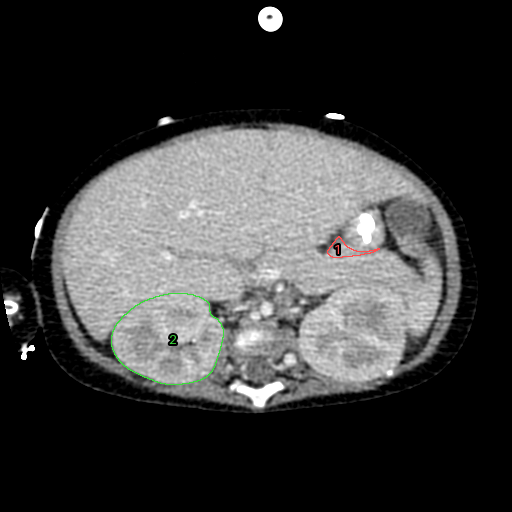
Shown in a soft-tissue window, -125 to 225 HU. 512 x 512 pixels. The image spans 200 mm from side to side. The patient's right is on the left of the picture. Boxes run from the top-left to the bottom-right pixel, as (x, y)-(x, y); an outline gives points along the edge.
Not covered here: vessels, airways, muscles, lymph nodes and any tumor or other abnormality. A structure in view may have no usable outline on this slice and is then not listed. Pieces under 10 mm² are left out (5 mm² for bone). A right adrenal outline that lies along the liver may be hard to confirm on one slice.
Transverse CT slice, girl under 2 years old, contrast-enhanced.
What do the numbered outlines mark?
1: small bowel
2: right kidney
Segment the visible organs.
- Liver: outline (239, 128) (290, 130) (354, 148) (402, 173) (429, 202) (424, 204) (400, 194) (360, 207) (323, 241) (298, 251) (276, 247) (261, 250) (247, 270) (244, 291) (238, 297) (212, 300) (183, 290) (157, 293) (127, 308) (113, 323) (104, 340) (93, 338) (70, 300) (60, 260) (66, 226) (82, 194) (103, 174) (140, 154) (189, 138)
- Right kidney: outline (168, 293) (187, 293) (203, 298) (223, 328) (215, 365) (200, 380) (182, 384) (154, 381) (124, 366) (112, 349) (112, 331) (121, 317) (140, 302)
- Vertebral canal: outline (253, 355) (268, 356) (272, 360) (274, 365) (274, 374) (269, 381) (265, 383) (253, 383) (248, 381) (244, 377) (242, 373) (242, 366) (245, 360)
- Pancreas: outline (312, 248) (319, 248) (330, 258) (358, 257) (389, 249) (414, 269) (420, 282) (419, 292) (406, 312) (401, 293) (382, 282) (353, 281) (320, 294) (307, 295) (278, 271) (258, 269) (255, 265) (258, 256) (266, 250) (302, 253)
- Left kidney: outline (355, 283) (381, 284) (400, 296) (405, 315) (405, 337) (396, 367) (373, 379) (352, 383) (328, 377) (311, 367) (299, 353) (298, 335) (302, 319) (311, 310) (323, 304) (334, 290)
- Small bowel: (327, 236)-(379, 257)
- Stomach: outline (371, 206) (376, 208) (382, 217) (384, 226) (383, 242) (380, 246) (372, 249) (354, 248) (344, 240) (342, 236) (342, 227) (356, 212)
- Large bowel: outline (400, 198) (414, 200) (427, 210) (431, 224) (427, 240) (436, 251) (438, 259) (417, 259) (405, 254) (399, 248) (386, 223) (384, 211) (388, 204)
- Spleen: outline (427, 261) (436, 262) (441, 270) (439, 302) (434, 317) (424, 334) (420, 337) (412, 337) (407, 332) (406, 317) (421, 292) (423, 283) (423, 266)
- Bone: (5, 300)-(17, 313); (231, 382)-(283, 406); (237, 331)-(260, 346)
- Body surface (skin): outline (242, 108) (289, 108) (346, 118) (407, 154) (450, 198) (467, 230) (476, 265) (478, 295) (475, 314) (463, 344) (436, 375) (404, 391) (361, 402) (269, 413) (217, 412) (144, 403) (97, 391) (72, 378) (45, 351) (23, 342) (15, 334) (1, 309) (1, 305) (5, 305) (1, 273) (24, 263) (43, 213) (80, 171) (116, 142) (160, 120)